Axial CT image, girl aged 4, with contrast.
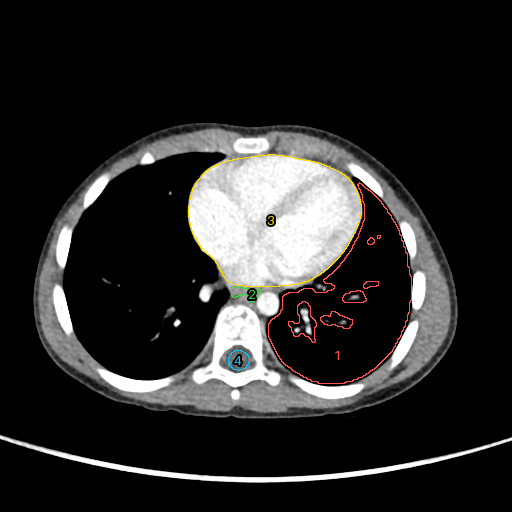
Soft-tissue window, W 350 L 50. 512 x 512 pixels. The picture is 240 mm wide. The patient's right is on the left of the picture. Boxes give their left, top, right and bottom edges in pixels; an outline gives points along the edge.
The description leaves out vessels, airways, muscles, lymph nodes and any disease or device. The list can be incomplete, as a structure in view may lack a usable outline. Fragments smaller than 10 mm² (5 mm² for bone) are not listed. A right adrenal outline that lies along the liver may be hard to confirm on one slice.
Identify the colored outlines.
1: left lung
2: esophagus
3: heart
4: vertebral canal
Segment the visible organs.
Right lung: outline (185, 154) (220, 156) (204, 168) (189, 186) (185, 199) (185, 223) (197, 249) (213, 263) (215, 269) (199, 285) (198, 302) (209, 306) (215, 296) (225, 293) (226, 297) (215, 312) (205, 342) (190, 361) (160, 377) (129, 377) (99, 361) (86, 348) (74, 328) (64, 287) (72, 237) (87, 210) (115, 180) (131, 170) with a hole (98, 274) (122, 285) (113, 288) (105, 302) (99, 295) (106, 286) with a hole (176, 302) (180, 304) (178, 316) (182, 324) (176, 330) (167, 323) (160, 342) (153, 342) (148, 347) (145, 343) (158, 327) (155, 320) (168, 305) with a hole (114, 303) (126, 303) (134, 309) (128, 316) (124, 310) (112, 308)
Heart: outline (268, 154) (318, 162) (344, 174) (360, 199) (359, 222) (340, 256) (308, 281) (279, 286) (233, 284) (225, 279) (192, 233) (188, 217) (190, 195) (197, 180) (212, 166) (227, 160)
Vertebral canal: left=228, top=350, right=249, bottom=370
Esophagus: left=231, top=286, right=260, bottom=302
Left lung: outline (359, 182) (381, 201) (401, 235) (411, 276) (409, 312) (392, 351) (374, 369) (352, 381) (318, 383) (303, 377) (281, 361) (268, 337) (268, 323) (280, 312) (284, 294) (303, 288) (325, 292) (334, 287) (323, 279) (349, 252) (364, 219) with a hole (357, 290) (363, 293) (364, 301) (345, 302) (342, 299) (346, 293) with a hole (303, 301) (310, 307) (310, 316) (316, 323) (313, 342) (303, 333) (295, 336) (288, 324) (289, 321) (299, 322) (297, 306) with a hole (332, 311) (351, 319) (350, 326) (325, 324) (320, 318) (329, 316)
Bone: outline (56, 286) (58, 286) (62, 290) (65, 298) (67, 311) (71, 323) (71, 330) (68, 333) (62, 327) (55, 310) (53, 294); left=56, top=228, right=70, bottom=266; left=84, top=176, right=107, bottom=206; outline (101, 369) (133, 380) (154, 381) (168, 378) (169, 381) (166, 385) (151, 391) (127, 391) (120, 389) (108, 382) (98, 371); left=142, top=153, right=153, bottom=162; outline (238, 306) (249, 308) (257, 317) (262, 339) (261, 364) (266, 370) (263, 374) (265, 376) (269, 372) (277, 374) (279, 380) (275, 385) (264, 379) (252, 379) (243, 385) (232, 386) (216, 377) (211, 377) (200, 383) (193, 378) (196, 371) (205, 369) (213, 360) (215, 330) (219, 315) (227, 307) (235, 308) with a hole (237, 343) (242, 344) (252, 352) (257, 362) (253, 369) (234, 373) (219, 366) (218, 360) (223, 352); left=234, top=138, right=268, bottom=153; outline (294, 380) (303, 380) (311, 384) (328, 387) (349, 386) (356, 384) (361, 384) (362, 387) (356, 393) (350, 396) (340, 398) (323, 398) (304, 390); outline (351, 164) (361, 168) (378, 183) (382, 192) (381, 195) (375, 192) (362, 180) (353, 174) (349, 167); outline (414, 321) (417, 322) (417, 329) (413, 341) (401, 360) (392, 366) (392, 356) (404, 332) (408, 326); left=400, top=222, right=416, bottom=256; left=412, top=272, right=425, bottom=308
Body surface (skin): outline (199, 122) (248, 126) (288, 124) (325, 130) (368, 152) (401, 182) (420, 207) (441, 245) (453, 277) (457, 301) (452, 340) (441, 359) (423, 378) (390, 399) (344, 415) (257, 423) (200, 419) (122, 403) (87, 387) (51, 358) (36, 328) (34, 280) (42, 247) (59, 210) (77, 186) (119, 150) (163, 128)